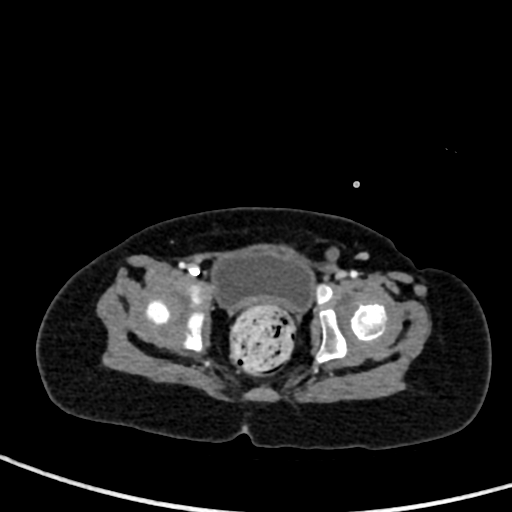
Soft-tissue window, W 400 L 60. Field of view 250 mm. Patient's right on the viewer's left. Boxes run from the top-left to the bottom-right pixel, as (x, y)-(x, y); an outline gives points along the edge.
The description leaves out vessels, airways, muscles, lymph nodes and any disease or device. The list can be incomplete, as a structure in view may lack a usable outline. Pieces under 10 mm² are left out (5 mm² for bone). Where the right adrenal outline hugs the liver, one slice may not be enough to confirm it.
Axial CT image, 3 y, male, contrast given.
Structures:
Urinary bladder: outline (252, 251) (283, 254) (305, 263) (311, 269) (314, 299) (304, 313) (274, 303) (231, 308) (218, 303) (212, 284) (212, 269) (216, 260) (222, 256)
Rectum: outline (259, 305) (273, 305) (284, 310) (293, 321) (295, 330) (293, 348) (287, 363) (280, 370) (269, 375) (254, 375) (242, 371) (234, 364) (230, 354) (229, 339) (233, 322) (245, 310)
Right femoral head: (146, 299)-(168, 323)
Left femoral head: (350, 304)-(387, 341)
Other bones: (185, 314)-(202, 350); (193, 291)-(198, 302); (317, 309)-(346, 362); (318, 286)-(332, 303)
Outer skin contour: outline (247, 206) (297, 208) (348, 218) (384, 236) (414, 262) (443, 270) (463, 281) (483, 310) (491, 343) (489, 384) (483, 403) (472, 420) (451, 435) (412, 446) (320, 451) (266, 448) (242, 439) (219, 443) (174, 439) (87, 421) (58, 407) (40, 377) (36, 340) (44, 314) (61, 287) (90, 261) (148, 226) (187, 214)